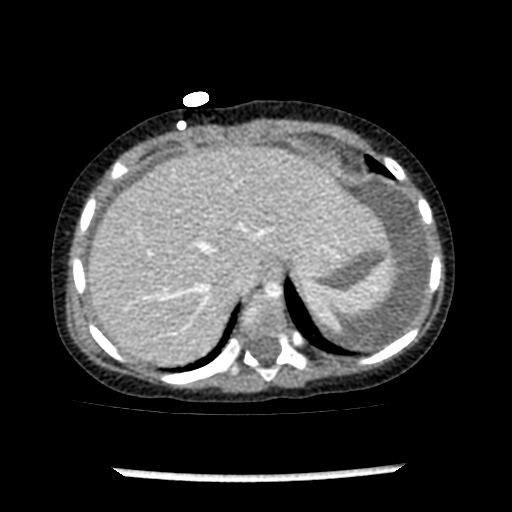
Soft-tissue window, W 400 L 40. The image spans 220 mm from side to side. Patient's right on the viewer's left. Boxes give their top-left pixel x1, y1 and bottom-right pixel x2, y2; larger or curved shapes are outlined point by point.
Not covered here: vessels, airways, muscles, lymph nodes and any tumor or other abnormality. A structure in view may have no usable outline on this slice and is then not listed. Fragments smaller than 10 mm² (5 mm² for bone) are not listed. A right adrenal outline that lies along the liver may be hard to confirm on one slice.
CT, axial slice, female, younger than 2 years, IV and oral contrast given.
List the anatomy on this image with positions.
- Spinal canal: outline [266, 336, 270, 336, 275, 339, 279, 345, 279, 351, 275, 359, 268, 364, 260, 362, 252, 353, 252, 345, 256, 341]
- Right lung: x1=195 y1=349 x2=217 y2=366; x1=222 y1=321 x2=233 y2=341
- Left lung: outline [287, 282, 289, 282, 292, 285, 305, 308, 309, 318, 319, 334, 331, 344, 334, 347, 334, 349, 325, 349, 314, 344, 297, 327, 290, 315, 286, 303, 285, 287]; x1=367 y1=158 x2=387 y2=174; about 2.3 cm² on this slice
- Esophagus: x1=261 y1=261 x2=285 y2=283
- Liver: outline [242, 145, 281, 148, 321, 167, 375, 213, 385, 228, 389, 248, 385, 252, 364, 252, 323, 276, 299, 275, 290, 263, 270, 258, 257, 267, 240, 291, 209, 351, 201, 357, 174, 365, 146, 362, 126, 350, 110, 334, 97, 311, 89, 280, 89, 253, 94, 234, 117, 196, 144, 173, 186, 154]; about 74.3 cm² on this slice
- Spleen: outline [390, 250, 395, 273, 388, 298, 377, 307, 360, 307, 356, 312, 346, 312, 335, 305, 331, 305, 330, 308, 341, 326, 342, 333, 338, 335, 324, 325, 318, 319, 314, 308, 304, 295, 302, 281, 310, 280, 320, 286, 327, 286, 336, 291, 344, 292, 375, 268]; about 5.6 cm² on this slice
- Skeleton: x1=73 y1=259 x2=85 y2=292; x1=80 y1=199 x2=95 y2=231; outline [91, 325, 95, 327, 115, 348, 116, 352, 121, 359, 117, 359, 110, 355, 95, 340, 90, 331]; x1=113 y1=164 x2=126 y2=177; outline [232, 339, 237, 341, 239, 348, 232, 362, 225, 370, 216, 372, 207, 377, 184, 384, 170, 383, 162, 378, 167, 375, 180, 374, 196, 370, 209, 364, 227, 347]; x1=245 y1=354 x2=257 y2=366; outline [282, 336, 285, 337, 288, 345, 304, 358, 305, 365, 302, 368, 299, 368, 288, 362, 282, 363, 278, 367, 273, 378, 266, 380, 256, 369, 260, 368, 268, 370, 276, 368, 278, 366, 276, 361, 282, 350, 280, 343]; x1=292 y1=332 x2=302 y2=345; outline [413, 330, 416, 330, 415, 336, 409, 343, 400, 350, 379, 361, 373, 363, 362, 363, 362, 360, 370, 358, 377, 354, 387, 346]; x1=386 y1=159 x2=403 y2=178; x1=419 y1=200 x2=429 y2=221; x1=430 y1=257 x2=440 y2=290
- Outer skin contour: outline [278, 101, 314, 104, 360, 118, 399, 142, 428, 176, 449, 223, 454, 259, 451, 300, 435, 340, 418, 361, 382, 383, 306, 397, 280, 396, 240, 402, 186, 401, 167, 396, 131, 395, 100, 382, 70, 354, 60, 337, 54, 315, 51, 273, 54, 234, 62, 205, 75, 180, 112, 141, 153, 116, 184, 108, 213, 112]